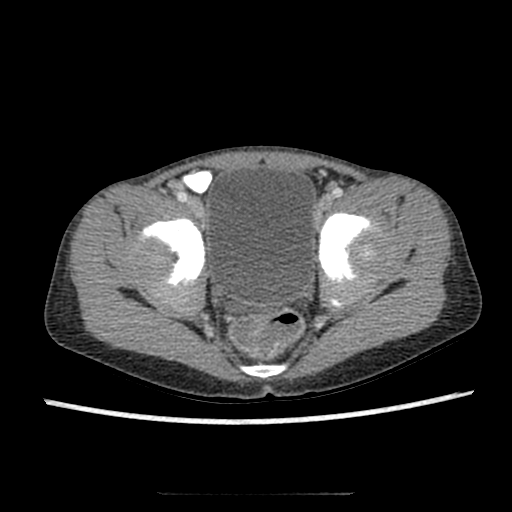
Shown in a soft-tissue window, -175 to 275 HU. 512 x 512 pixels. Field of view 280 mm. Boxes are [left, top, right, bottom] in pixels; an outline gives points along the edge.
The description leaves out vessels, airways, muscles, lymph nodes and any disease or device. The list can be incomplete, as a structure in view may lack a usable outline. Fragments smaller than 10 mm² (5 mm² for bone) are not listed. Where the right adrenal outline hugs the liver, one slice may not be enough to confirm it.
Transverse CT slice, 8 y, boy, with intravenous and oral contrast.
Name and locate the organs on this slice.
Large bowel: [182, 170, 213, 193]; area 1.6 cm²
Bladder: outline 254,167 300,172 307,177 314,191 314,267 311,279 301,292 273,303 247,303 224,293 214,284 208,264 210,189 222,173; area 39.7 cm²
Rectum: outline 271,307 288,308 296,312 304,321 303,329 296,340 277,355 265,358 254,357 237,346 231,336 230,321 240,310 257,310; area 8.9 cm²
Bone: outline 176,219 188,219 197,228 203,243 204,261 200,272 195,278 187,280 184,278 174,285 168,281 174,272 175,264 180,258 178,252 176,250 172,251 171,246 157,236 146,235 144,230 158,221; [242, 365, 285, 377]; outline 336,213 361,216 369,223 367,227 362,228 344,248 348,255 347,262 352,277 349,279 344,276 339,281 337,277 332,279 326,274 319,260 322,227 325,221
Body surface (skin): outline 249,145 312,150 362,166 403,174 433,189 450,207 459,224 477,278 481,309 475,323 449,341 364,381 322,393 253,401 199,397 160,387 59,345 46,327 45,303 62,237 79,209 94,194 115,182 199,153